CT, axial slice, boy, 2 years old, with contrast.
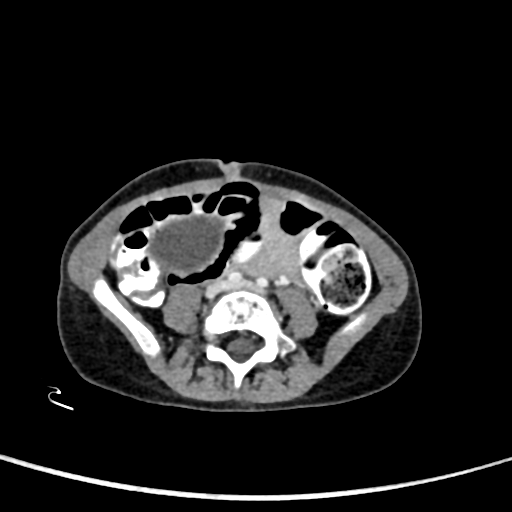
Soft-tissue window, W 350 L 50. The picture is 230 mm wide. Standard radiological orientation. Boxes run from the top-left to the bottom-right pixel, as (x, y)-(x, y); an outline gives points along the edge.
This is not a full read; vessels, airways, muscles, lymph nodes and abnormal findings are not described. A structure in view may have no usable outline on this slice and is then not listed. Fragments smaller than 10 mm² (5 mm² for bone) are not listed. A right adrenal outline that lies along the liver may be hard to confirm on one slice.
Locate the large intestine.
Outline (138, 204) (146, 207) (156, 223) (149, 236) (149, 245) (151, 254) (163, 270) (163, 283) (167, 290) (163, 303) (155, 308) (138, 305) (127, 298) (120, 291) (115, 270) (109, 263) (109, 249) (114, 230) (121, 219); outline (256, 231) (260, 232) (264, 239) (263, 245) (260, 250) (252, 257) (239, 264) (232, 263) (231, 258) (234, 253) (242, 243); outline (326, 218) (335, 219) (356, 237) (369, 264) (369, 291) (363, 302) (346, 315) (323, 309) (300, 272) (301, 239).
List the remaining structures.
Small intestine: outline (233, 180) (246, 180) (325, 214) (299, 238) (298, 277) (292, 280) (285, 275) (274, 278) (254, 276) (239, 269) (265, 245) (263, 233) (256, 229) (231, 253) (229, 271) (224, 276) (203, 287) (179, 285) (170, 289) (165, 283) (165, 271) (192, 272) (205, 267) (214, 259) (224, 240) (226, 224) (219, 216) (208, 212) (177, 215) (159, 223) (146, 201) (212, 188)
Urinary bladder: outline (187, 215) (215, 216) (224, 223) (225, 228) (217, 250) (206, 264) (197, 269) (181, 271) (167, 267) (155, 258) (150, 238) (153, 231) (162, 223) (175, 217)
Skeleton: outline (99, 281) (103, 281) (120, 304) (151, 333) (158, 345) (158, 349) (155, 353) (151, 354) (146, 352) (127, 326) (97, 299) (94, 294) (94, 289) (97, 282); outline (233, 292) (249, 292) (261, 297) (267, 303) (280, 331) (295, 345) (283, 355) (277, 353) (270, 361) (255, 363) (238, 384) (231, 370) (223, 362) (207, 356) (207, 350) (212, 346) (225, 352) (235, 362) (243, 363) (265, 345) (265, 339) (250, 329) (230, 329) (220, 333) (212, 333) (207, 329) (206, 320) (213, 308) (223, 297); (349, 318)-(360, 327)
Outer skin contour: outline (196, 158) (264, 163) (307, 175) (343, 196) (399, 244) (417, 279) (421, 334) (411, 363) (397, 380) (370, 395) (333, 405) (220, 412) (139, 401) (99, 387) (73, 368) (62, 347) (57, 325) (60, 263) (70, 236) (102, 203) (137, 176) (164, 164)